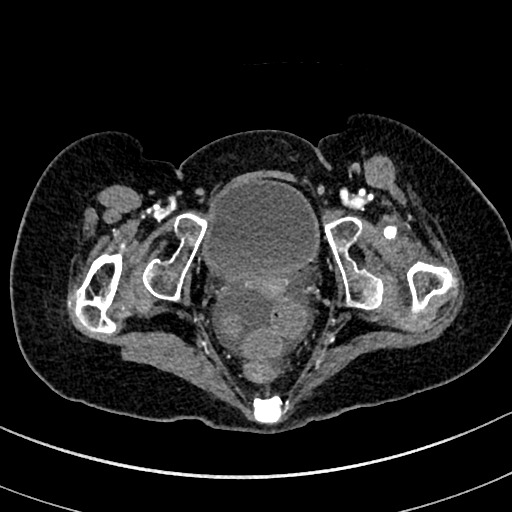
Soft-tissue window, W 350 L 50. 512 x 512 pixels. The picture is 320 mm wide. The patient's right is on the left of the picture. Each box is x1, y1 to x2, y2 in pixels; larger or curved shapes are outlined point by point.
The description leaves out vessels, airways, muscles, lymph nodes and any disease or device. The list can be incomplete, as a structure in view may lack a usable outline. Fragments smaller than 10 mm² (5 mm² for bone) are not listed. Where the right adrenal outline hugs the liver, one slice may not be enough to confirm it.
Axial CT, girl aged 9, contrast given.
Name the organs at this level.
Large intestine, urinary bladder, rectum, uterus and cervix, right proximal femur and left proximal femur.
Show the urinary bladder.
Outline [247, 180, 287, 184, 299, 191, 311, 205, 319, 228, 319, 248, 307, 265, 290, 275, 258, 283, 235, 283, 217, 275, 206, 261, 204, 243, 214, 201, 228, 187].
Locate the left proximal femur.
At x1=384 y1=226 x2=396 y2=239; outline [416, 262, 423, 262, 449, 269, 451, 273, 451, 283, 448, 292, 437, 294, 430, 298, 423, 313, 419, 315, 412, 315, 411, 293, 407, 281, 407, 272].
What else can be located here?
- Large intestine: outline [228, 314, 234, 314, 241, 318, 242, 327, 239, 332, 227, 333, 222, 328, 222, 320]; outline [288, 295, 295, 297, 306, 311, 307, 328, 303, 335, 286, 341, 282, 351, 275, 357, 252, 359, 245, 356, 241, 350, 241, 344, 246, 336, 260, 328, 268, 328, 270, 326, 269, 313, 272, 306, 278, 299]
- Rectum: outline [250, 361, 264, 361, 275, 366, 281, 364, 282, 369, 279, 372, 278, 376, 272, 381, 257, 382, 249, 379, 243, 371, 244, 364]
- Uterus and cervix: outline [279, 280, 283, 280, 285, 282, 284, 291, 279, 295, 264, 295, 258, 292, 255, 288, 255, 286, 258, 284]
- Right proximal femur: outline [103, 254, 119, 254, 122, 257, 121, 276, 113, 300, 105, 312, 115, 324, 115, 331, 112, 332, 96, 332, 85, 328, 74, 312, 75, 292, 82, 285, 93, 261]
- Other bones: outline [182, 214, 192, 214, 204, 220, 206, 228, 183, 275, 178, 298, 158, 297, 145, 286, 143, 281, 144, 271, 152, 260, 170, 261, 175, 255, 180, 239, 173, 234, 174, 224, 177, 217]; outline [275, 396, 277, 396, 281, 401, 279, 405, 280, 414, 278, 418, 275, 421, 271, 422, 258, 420, 254, 414, 254, 400, 256, 398, 261, 400, 268, 400]; outline [347, 217, 356, 218, 361, 222, 361, 233, 345, 249, 349, 258, 354, 262, 356, 268, 370, 273, 379, 279, 382, 284, 381, 301, 376, 307, 367, 309, 356, 305, 349, 305, 346, 301, 347, 292, 344, 278, 328, 241, 325, 227, 327, 224]
- Skin surface: outline [361, 114, 392, 118, 431, 141, 466, 173, 510, 228, 510, 332, 478, 365, 435, 389, 399, 401, 356, 409, 286, 434, 268, 437, 225, 433, 195, 421, 162, 423, 107, 413, 59, 396, 31, 369, 22, 355, 14, 330, 9, 290, 10, 265, 30, 195, 43, 171, 65, 147, 88, 134, 119, 131, 132, 136, 151, 157, 180, 162, 219, 138, 251, 130, 280, 130, 307, 140, 319, 140]